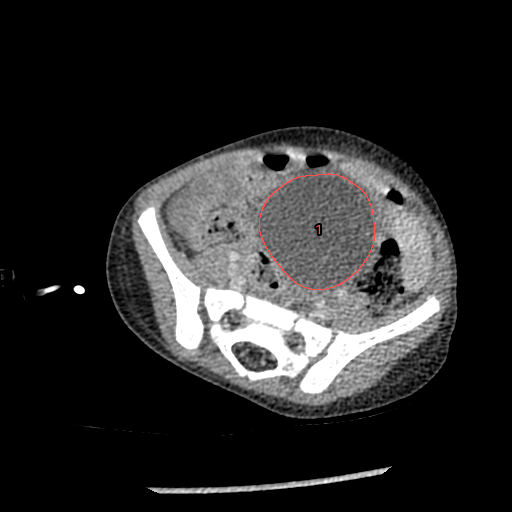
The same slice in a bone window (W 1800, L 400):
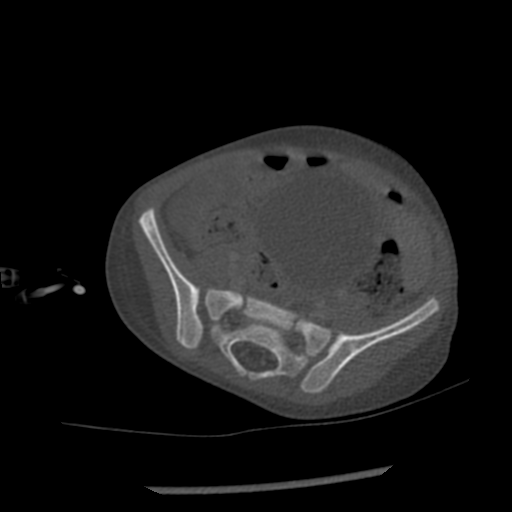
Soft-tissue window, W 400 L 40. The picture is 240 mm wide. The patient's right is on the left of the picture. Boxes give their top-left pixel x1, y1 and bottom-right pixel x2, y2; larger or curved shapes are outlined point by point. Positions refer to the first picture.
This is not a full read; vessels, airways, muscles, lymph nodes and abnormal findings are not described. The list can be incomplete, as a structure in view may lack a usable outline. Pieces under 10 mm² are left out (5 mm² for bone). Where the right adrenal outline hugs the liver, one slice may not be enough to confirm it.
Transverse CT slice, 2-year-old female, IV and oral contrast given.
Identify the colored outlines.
1: urinary bladder
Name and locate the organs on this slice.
Urinary bladder: outline [328, 173, 346, 178, 366, 194, 373, 214, 374, 240, 366, 260, 349, 278, 333, 287, 311, 289, 295, 283, 271, 256, 260, 235, 259, 217, 267, 198, 286, 182, 299, 176]
Bones: outline [149, 208, 154, 209, 161, 238, 171, 259, 185, 277, 199, 288, 196, 312, 203, 327, 197, 346, 191, 349, 184, 347, 176, 339, 176, 302, 172, 285, 165, 268, 138, 222, 142, 213]; outline [209, 288, 232, 290, 289, 310, 331, 330, 331, 337, 314, 356, 307, 356, 306, 364, 293, 376, 275, 375, 253, 380, 246, 374, 241, 376, 212, 337, 211, 328, 218, 324, 227, 333, 259, 321, 234, 307, 214, 321, 204, 303] with a hole [238, 341, 251, 341, 266, 347, 277, 358, 278, 366, 262, 372, 249, 372, 231, 352, 231, 346]; outline [432, 296, 438, 301, 439, 309, 415, 327, 377, 342, 360, 352, 320, 392, 305, 392, 300, 387, 311, 367, 327, 355, 328, 348, 340, 332, 362, 334, 379, 329, 405, 317]
Skin surface: outline [293, 126, 320, 126, 346, 131, 399, 156, 432, 194, 451, 238, 457, 271, 457, 310, 446, 357, 436, 374, 420, 389, 376, 409, 319, 419, 292, 418, 265, 409, 189, 373, 156, 353, 127, 326, 110, 294, 106, 275, 110, 235, 120, 210, 139, 188, 210, 150, 249, 136]